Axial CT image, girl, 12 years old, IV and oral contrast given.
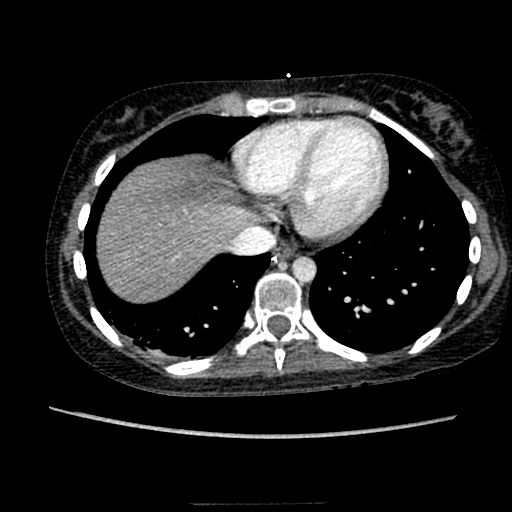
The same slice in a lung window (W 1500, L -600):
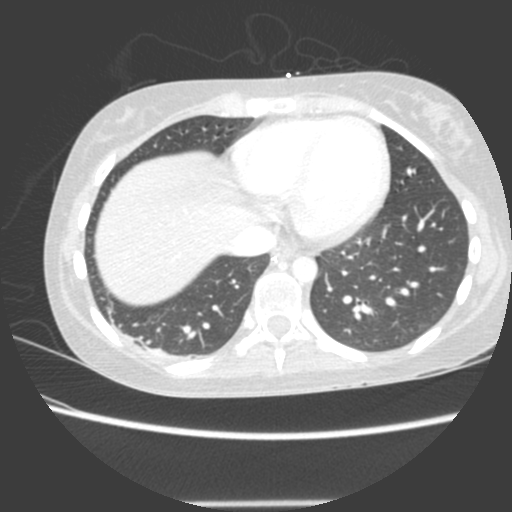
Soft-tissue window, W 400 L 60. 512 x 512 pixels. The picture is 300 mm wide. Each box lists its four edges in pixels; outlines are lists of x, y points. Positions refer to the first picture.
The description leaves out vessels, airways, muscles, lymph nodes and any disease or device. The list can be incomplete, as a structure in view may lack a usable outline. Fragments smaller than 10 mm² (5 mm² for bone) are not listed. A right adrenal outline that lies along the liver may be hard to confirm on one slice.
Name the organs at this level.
Spinal canal, right lung, left lung, heart, esophagus, right breast, left breast and liver.
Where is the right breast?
Outline (195, 81) (211, 83) (212, 93) (208, 99) (167, 114) (153, 126) (104, 153) (88, 171) (76, 172) (71, 169) (70, 157) (80, 138) (90, 123) (107, 107) (141, 90).
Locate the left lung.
Outline (381, 126) (403, 137) (434, 166) (459, 203) (467, 223) (469, 242) (465, 272) (441, 318) (405, 345) (384, 351) (364, 351) (336, 340) (321, 327) (310, 306) (310, 291) (318, 274) (316, 257) (353, 236) (373, 219) (384, 203) (390, 189) (390, 155) with a hole (431, 209) (434, 211) (423, 228) (418, 230) (419, 220) with a hole (345, 295) (352, 297) (349, 304) (342, 301) with a hole (387, 297) (392, 297) (396, 304) (389, 306) (385, 302) with a hole (362, 301) (373, 311) (371, 314) (362, 313) (357, 320) (351, 309).
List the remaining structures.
Spinal canal: left=266, top=315, right=291, bottom=335
Right lung: outline (203, 115) (251, 118) (254, 122) (220, 155) (201, 150) (185, 151) (160, 155) (134, 165) (110, 190) (99, 212) (93, 235) (93, 257) (103, 285) (118, 300) (132, 306) (156, 304) (175, 295) (219, 256) (269, 256) (269, 262) (255, 280) (251, 299) (235, 332) (210, 353) (176, 355) (160, 347) (151, 347) (150, 340) (144, 341) (141, 335) (133, 337) (124, 333) (111, 317) (108, 319) (102, 314) (92, 293) (84, 257) (86, 225) (102, 183) (121, 160) (171, 124) with a hole (183, 325) (189, 325) (196, 334) (189, 339) (181, 329)
Heart: outline (334, 116) (361, 118) (379, 132) (387, 155) (388, 184) (377, 207) (350, 236) (333, 245) (323, 246) (296, 231) (288, 208) (280, 198) (250, 193) (242, 188) (233, 170) (231, 150) (240, 139) (266, 124) (289, 118)
Esophagus: left=270, top=246, right=289, bottom=265
Left breast: outline (352, 74) (411, 78) (436, 88) (455, 101) (481, 135) (493, 165) (492, 180) (480, 186) (472, 183) (434, 146) (401, 121) (377, 107) (326, 89) (321, 84) (325, 78)
Liver: outline (187, 154) (206, 154) (225, 165) (261, 217) (244, 225) (222, 251) (171, 294) (146, 303) (125, 301) (109, 288) (98, 264) (96, 238) (104, 209) (120, 182) (139, 165)
Bones: left=73, top=251, right=85, bottom=277; left=77, top=204, right=89, bottom=229; outline (92, 308) (94, 308) (100, 314) (107, 324) (115, 332) (117, 339) (120, 343) (119, 345) (112, 342) (96, 325) (91, 314); left=95, top=155, right=114, bottom=184; left=167, top=359, right=208, bottom=375; outline (275, 273) (286, 274) (298, 285) (301, 292) (299, 303) (302, 313) (308, 310) (317, 326) (327, 336) (339, 344) (360, 352) (365, 359) (356, 361) (322, 349) (319, 346) (318, 338) (304, 324) (301, 316) (298, 321) (308, 336) (282, 340) (291, 327) (289, 318) (283, 313) (271, 315) (266, 322) (266, 327) (275, 341) (262, 339) (250, 344) (245, 353) (238, 353) (236, 346) (258, 325) (255, 312) (256, 287) (265, 276); left=245, top=314, right=253, bottom=327; left=246, top=99, right=295, bottom=116; left=275, top=349, right=284, bottom=369; outline (373, 109) (399, 125) (418, 139) (427, 147) (432, 155) (427, 155) (398, 131) (389, 125) (381, 121) (378, 121) (372, 117) (370, 113); outline (436, 328) (439, 329) (439, 333) (432, 341) (419, 351) (414, 353) (410, 352) (419, 338); left=457, top=276, right=471, bottom=303; left=462, top=201, right=476, bottom=223; left=469, top=237, right=480, bottom=262
Skin surface: outline (356, 72) (398, 74) (442, 90) (463, 107) (481, 135) (510, 211) (510, 299) (495, 340) (478, 355) (449, 369) (389, 383) (283, 395) (164, 395) (131, 387) (87, 365) (64, 338) (54, 315) (46, 284) (44, 249) (62, 174) (76, 141) (92, 119) (113, 102) (160, 84) (192, 80) (260, 81)